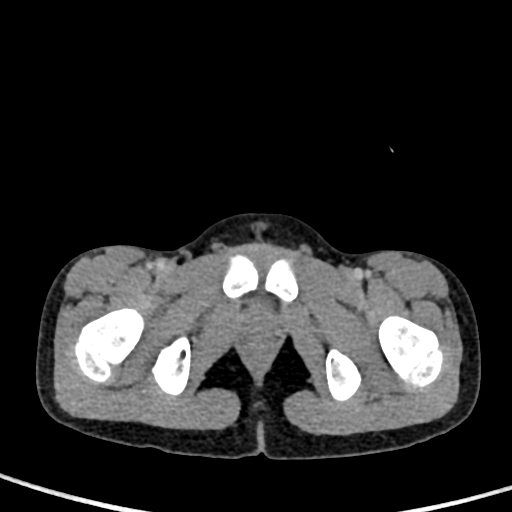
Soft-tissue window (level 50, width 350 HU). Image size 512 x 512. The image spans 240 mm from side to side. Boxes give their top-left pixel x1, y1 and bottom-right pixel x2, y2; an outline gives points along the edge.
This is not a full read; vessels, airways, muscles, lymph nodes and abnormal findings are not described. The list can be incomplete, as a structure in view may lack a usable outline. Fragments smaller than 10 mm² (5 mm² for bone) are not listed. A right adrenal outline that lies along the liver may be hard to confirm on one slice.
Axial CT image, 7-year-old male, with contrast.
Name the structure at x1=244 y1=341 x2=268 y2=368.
Rectum.
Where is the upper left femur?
Outline [390, 317, 403, 318, 435, 335, 437, 349, 441, 353, 442, 359, 435, 377, 424, 385, 415, 385, 405, 381, 386, 358, 379, 340, 379, 329, 382, 322].
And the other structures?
- Bladder: x1=248 y1=294 x2=273 y2=310
- Prostate gland: x1=242 y1=312 x2=276 y2=339
- Upper right femur: outline [121, 309, 134, 310, 142, 318, 139, 339, 122, 360, 117, 363, 106, 362, 110, 370, 108, 377, 102, 380, 93, 379, 83, 371, 80, 365, 76, 355, 76, 343, 86, 325]
- Remaining bones: x1=152 y1=337 x2=190 y2=394; x1=223 y1=256 x2=257 y2=297; x1=265 y1=260 x2=297 y2=301; x1=326 y1=349 x2=360 y2=400
- Body surface (skin): outline [246, 213, 291, 216, 347, 251, 404, 250, 423, 254, 447, 267, 469, 297, 479, 335, 479, 390, 468, 415, 442, 435, 403, 449, 309, 460, 177, 455, 97, 439, 54, 419, 38, 394, 36, 349, 44, 302, 63, 267, 78, 255, 102, 246, 173, 248, 222, 219]